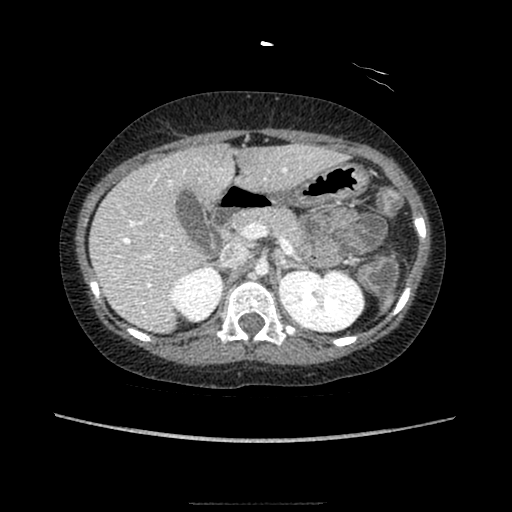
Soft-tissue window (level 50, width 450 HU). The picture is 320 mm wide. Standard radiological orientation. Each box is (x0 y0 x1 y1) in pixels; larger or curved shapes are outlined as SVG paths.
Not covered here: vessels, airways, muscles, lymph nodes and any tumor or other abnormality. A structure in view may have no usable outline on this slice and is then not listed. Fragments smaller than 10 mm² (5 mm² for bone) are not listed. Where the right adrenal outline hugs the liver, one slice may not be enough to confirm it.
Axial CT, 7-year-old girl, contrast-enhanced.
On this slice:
Liver at outline M208 144H228L232 148L299 144L333 150L350 157L277 191L258 192L231 183L210 207L204 205L193 184L181 185L171 200L173 219L205 259L169 285L166 296L175 314V326L170 333H158L129 321L109 302L90 260V228L106 196L125 177L171 154Z; 74.3 cm². Right kidney at outline M203 267L212 268L219 274L222 283L221 295L214 309L206 317L198 321H193L186 319L176 310L171 300V291L180 278L193 270Z; 8.3 cm². Gallbladder at outline M186 185L193 188L203 207L214 245V251L211 255H207L199 250L189 240L174 216L173 203L175 195Z; 6.7 cm². Duodenum at outline M232 186L243 188L259 194H266L271 198L274 204L273 206L269 207L243 208L235 213L224 227L219 230L214 228L212 225V213L223 195Z; 5.2 cm². Pancreas at outline M268 208H284L291 210L296 215L302 236V244L298 249H296L284 237L274 233L264 223L258 221L247 223L241 229V234L250 241L247 245L227 239L223 236V232L230 221L242 211Z; 7.1 cm². Spinal canal at outline M252 314L259 316L262 319L263 324L256 332L250 334L242 328L239 321L243 316Z. The stomach is at outline M347 162L359 163L369 173V183L366 189L358 195L306 207L289 205L276 197L277 194L290 190L325 170Z; 9.8 cm². Left kidney at outline M298 270L313 272L320 277L327 271L335 270L352 278L359 287L364 301L358 316L346 327L330 332L314 331L297 323L283 306L278 292L282 278Z; 16.5 cm². Small intestine: outline M331 205L370 211L380 215L386 222L385 239L376 248L363 253H349L330 267H313L302 256L305 237L300 219L311 210Z; 15.9 cm². Large intestine: outline M388 255L392 256L397 262V279L394 286L389 292L384 297L379 299L369 293L362 286L357 276V269L363 264Z; outline M380 186H385L397 191L405 200L404 204L391 217L382 213L377 207L376 200Z; 7.7 cm². Spleen at (378 294 394 315). The bones are at (90 282 99 296); (128 328 149 340); outline M250 281L259 284L273 298L275 312L282 325L281 332L285 334L279 344L265 339H255L256 334L264 326L265 321L254 310L243 313L237 321L240 328L246 334V339H228L223 341L217 334L223 329L224 312L227 311L229 303L227 297L230 295V291Z; (286 325 294 334); (333 336 355 346); (393 288 409 313); (414 218 425 237). The skin surface is at outline M222 90L298 94L344 106L385 131L407 153L427 181L437 202L445 234L441 285L433 308L417 336L399 356L383 367L317 386L256 385L238 389H201L147 379L117 366L96 348L80 326L62 280L60 231L66 208L82 176L108 144L143 114L178 98Z.